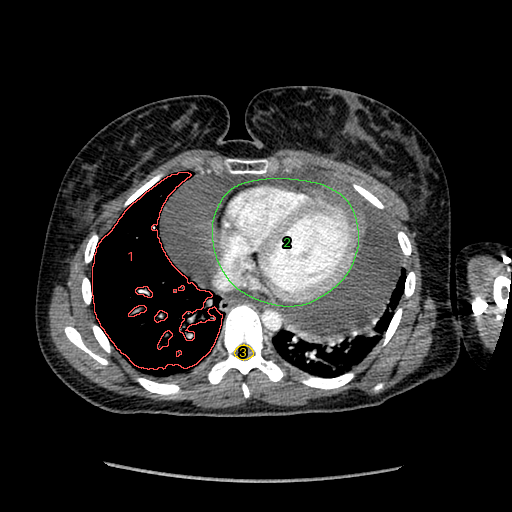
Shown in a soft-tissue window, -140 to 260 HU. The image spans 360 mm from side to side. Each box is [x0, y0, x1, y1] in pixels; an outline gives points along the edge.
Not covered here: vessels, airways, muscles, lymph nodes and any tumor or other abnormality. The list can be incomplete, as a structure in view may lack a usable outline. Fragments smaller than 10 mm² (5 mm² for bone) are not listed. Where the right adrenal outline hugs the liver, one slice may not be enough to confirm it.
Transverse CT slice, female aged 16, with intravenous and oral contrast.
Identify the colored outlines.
1: right lung
2: heart
3: spinal canal
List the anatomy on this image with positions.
- Spinal canal: [234, 344, 253, 360]
- Right lung: outline 178,172 191,175 167,197 157,224 151,228 157,230 165,254 187,281 212,294 201,309 192,313 187,311 182,316 184,320 179,330 187,340 191,340 194,333 185,330 187,327 213,320 215,318 207,311 214,306 222,314 221,325 210,351 196,364 187,368 177,364 168,364 163,369 141,368 116,348 96,318 92,298 94,254 101,239 133,202 167,176 with a hole 144,286 152,293 150,297 135,291 with a hole 139,305 143,305 146,309 129,316 128,314 with a hole 160,310 167,316 157,322 154,317 with a hole 168,330 172,334 168,344 159,349 157,345
- Left lung: outline 400,278 404,280 403,293 387,328 368,354 348,371 334,377 314,375 292,365 275,350 272,338 281,330 290,332 294,341 303,340 328,348 359,335 371,336
- Heart: outline 266,178 323,184 348,201 356,218 358,247 349,271 330,291 306,304 282,306 255,299 228,280 216,259 212,221 222,197 238,184
- Esophagus: [219, 296, 237, 310]
- Right breast: outline 190,95 211,96 226,106 229,124 223,138 212,147 181,152 154,168 114,197 84,233 68,235 60,231 55,221 56,199 63,178 79,151 99,131 124,114 158,100
- Left breast: outline 288,86 324,86 356,92 389,106 409,120 429,143 443,169 447,185 443,213 430,220 418,217 391,187 352,165 308,150 270,150 258,144 250,135 245,121 250,101 264,90
- Bones: outline 68,326 74,328 79,333 81,340 89,350 94,354 105,359 107,363 105,365 101,364 71,342 65,332 65,328; [81, 278, 91, 303]; outline 94,235 97,236 97,241 95,244 92,258 87,262 84,257 85,249 89,240; outline 94,326 97,326 107,338 110,346 110,350 108,352 99,344 95,338 93,332; outline 158,175 159,178 151,186 130,203 126,204 126,201 133,193 152,178; outline 140,378 145,378 157,383 173,384 177,386 178,391 177,393 166,395 150,392 140,383; outline 239,305 248,305 259,320 262,330 260,355 265,361 271,361 275,364 283,373 276,382 272,381 256,367 253,367 246,374 243,374 237,368 230,368 216,384 211,383 208,378 212,368 216,364 225,361 230,355 224,342 224,328 228,314 with a hole 243,341 249,344 256,353 244,361 231,354; [227, 157, 266, 173]; [242, 384, 249, 397]; outline 347,373 350,373 352,377 345,384 337,388 322,389 312,387 304,383 305,380 308,380 311,377 330,379 339,377; outline 355,184 367,190 375,196 381,202 383,207 379,208 366,199 355,189; outline 399,309 401,309 402,311 400,321 393,335 388,342 384,344 385,334 392,318; [397, 232, 411, 255]; [404, 272, 416, 296]; [493, 275, 510, 298]
- Skin surface: outline 281,86 326,86 348,90 377,100 399,113 425,137 443,168 449,191 453,245 462,248 480,242 494,242 511,247 511,295 489,357 478,363 462,356 443,375 382,403 329,413 258,417 116,413 85,400 70,389 47,363 38,343 35,321 36,288 46,230 58,189 71,162 98,131 116,118 145,104 176,96 202,94 216,98 227,106 230,132 240,136 244,133 244,117 251,100 264,90